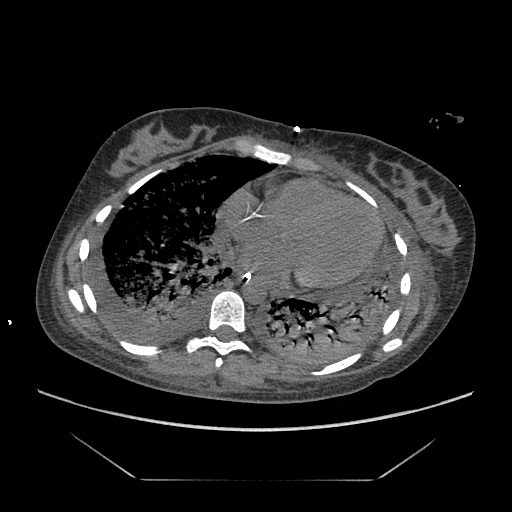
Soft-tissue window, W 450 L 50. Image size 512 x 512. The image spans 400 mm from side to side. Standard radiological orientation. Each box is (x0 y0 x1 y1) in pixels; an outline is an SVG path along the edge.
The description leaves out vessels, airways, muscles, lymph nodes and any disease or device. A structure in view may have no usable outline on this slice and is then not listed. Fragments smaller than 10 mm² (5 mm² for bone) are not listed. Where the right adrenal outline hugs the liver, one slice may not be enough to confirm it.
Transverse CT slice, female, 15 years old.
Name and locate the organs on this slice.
The vertebral canal is at (215 325 234 341). Right lung at outline M213 154L261 160L267 164V170L236 189L212 211L214 221L210 233L186 242L195 252L194 261L177 256L172 261H151L148 270L112 283L102 246L112 222L124 207V201L159 174Z; area 64.6 cm². Heart at outline M280 173H300L316 178L364 200L375 209L382 224L381 243L373 260L358 276L328 288H272L250 267L231 260L218 231L219 208L248 183Z; area 91.0 cm². Esophagus at (233 269 253 286); area 1.8 cm². Right breast at outline M192 108L241 114L245 119V131L153 163L119 185H106L92 173L91 163L96 153L123 126L155 112Z; area 39.4 cm². Left breast at outline M342 133L360 134L387 144L423 162L452 183L471 213L474 239L470 252L451 263L434 258L405 213L382 190L337 157L333 141Z; area 49.6 cm². Bone at outline M71 290H74L79 296L83 307L82 310L77 309L72 303L69 296V292Z; (79 240 89 259); (84 285 95 310); (96 206 110 221); (122 342 156 355); outline M153 172L156 173L133 192L129 191L130 188L136 182Z; outline M207 337L215 338L220 342H232L238 340L245 344L247 349H233L227 353L222 354L210 345H202L192 351L188 350V344L191 340L202 339Z; (210 292 243 331); (216 359 221 365); outline M257 146H262L273 152L285 154L288 156V159L285 163H277L274 161H268L263 159L257 156L255 153Z; outline M355 354L359 356L358 358L353 363L342 369L330 373H315L320 372L325 367L331 364Z; outline M349 184H352L364 191L371 197L375 203H370L353 189Z; outline M396 310L399 313L397 321L394 326L388 332L385 333L384 324L389 316Z; (384 339 400 351); (395 235 406 253); (400 274 410 293). The body surface (skin) is at outline M169 108H220L288 126L369 136L418 158L450 180L463 195L473 217V261L459 304L425 351L402 371L350 395L304 403H242L146 387L91 365L58 347L44 331L36 309L38 273L52 235L92 159L108 137L135 118Z.